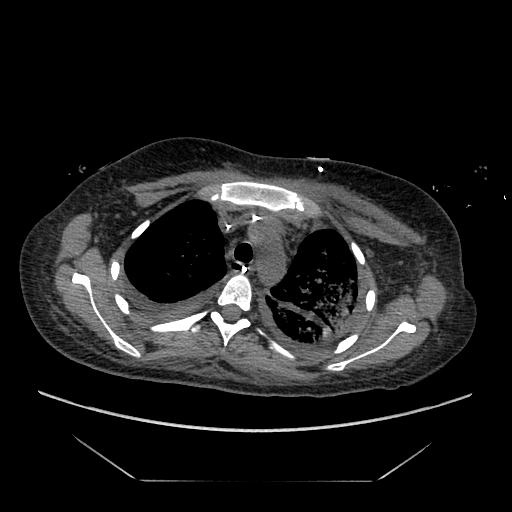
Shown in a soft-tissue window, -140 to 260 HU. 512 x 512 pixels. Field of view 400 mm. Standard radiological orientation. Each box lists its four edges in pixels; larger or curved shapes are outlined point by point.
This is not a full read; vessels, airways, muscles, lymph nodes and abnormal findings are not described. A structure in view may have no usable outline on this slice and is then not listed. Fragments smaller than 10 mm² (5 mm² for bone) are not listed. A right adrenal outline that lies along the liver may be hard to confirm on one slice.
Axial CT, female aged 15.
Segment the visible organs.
| Organ or tissue | Where |
|---|---|
| Right lung | outline (190, 200) (208, 203) (215, 213) (224, 241) (225, 274) (184, 299) (154, 301) (130, 281) (124, 269) (124, 258) (132, 244) (153, 222) |
| Spinal canal | left=221, top=304, right=241, bottom=320 |
| Esophagus | left=228, top=261, right=254, bottom=275 |
| Left lung | outline (324, 226) (337, 229) (349, 245) (357, 266) (357, 295) (351, 308) (342, 309) (329, 325) (322, 328) (316, 339) (309, 343) (299, 342) (276, 326) (266, 304) (266, 296) (283, 275) (292, 245) (306, 232) |
| Skeleton | outline (77, 273) (87, 276) (89, 279) (90, 288) (94, 297) (93, 301) (96, 306) (96, 309) (103, 318) (105, 324) (113, 333) (132, 346) (137, 351) (137, 355) (133, 355) (119, 348) (115, 344) (112, 336) (108, 333) (107, 328) (94, 311) (91, 303) (91, 298) (89, 296) (89, 292) (85, 286) (83, 284) (73, 282) (72, 277) (74, 274); left=111, top=262, right=119, bottom=278; left=116, top=295, right=128, bottom=313; left=132, top=221, right=148, bottom=237; outline (201, 313) (203, 313) (204, 315) (195, 321) (187, 329) (173, 331) (155, 331) (153, 329) (154, 326) (159, 324) (180, 320); outline (213, 312) (218, 313) (223, 320) (228, 324) (234, 324) (241, 319) (247, 320) (249, 324) (233, 334) (225, 343) (219, 328) (212, 319); left=213, top=195, right=218, bottom=199; left=218, top=275, right=251, bottom=309; left=220, top=182, right=303, bottom=210; left=273, top=344, right=290, bottom=356; outline (403, 322) (407, 322) (413, 325) (415, 327) (415, 330) (412, 332) (398, 332) (393, 343) (390, 346) (381, 346) (367, 355) (363, 355) (353, 361) (348, 362) (341, 369) (331, 369) (329, 367) (332, 364) (343, 362) (357, 355) (364, 354) (377, 343) (382, 344) (389, 341) (393, 333); outline (350, 336) (356, 336) (355, 341) (343, 351) (337, 352) (336, 350) (338, 345); left=352, top=244, right=363, bottom=262; left=366, top=291, right=374, bottom=309 |
| Outer skin contour | outline (170, 138) (214, 140) (264, 156) (325, 158) (360, 164) (402, 178) (430, 194) (455, 227) (461, 249) (463, 279) (475, 304) (475, 323) (466, 344) (443, 367) (414, 383) (396, 389) (374, 389) (334, 397) (258, 397) (178, 383) (126, 379) (91, 369) (62, 355) (40, 334) (26, 307) (20, 283) (20, 254) (24, 241) (33, 226) (86, 175) (148, 144) |